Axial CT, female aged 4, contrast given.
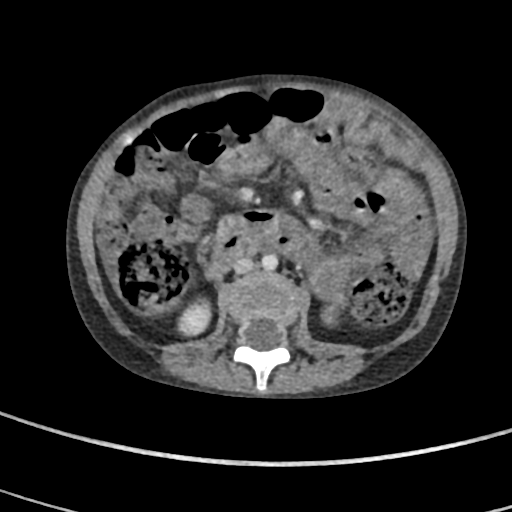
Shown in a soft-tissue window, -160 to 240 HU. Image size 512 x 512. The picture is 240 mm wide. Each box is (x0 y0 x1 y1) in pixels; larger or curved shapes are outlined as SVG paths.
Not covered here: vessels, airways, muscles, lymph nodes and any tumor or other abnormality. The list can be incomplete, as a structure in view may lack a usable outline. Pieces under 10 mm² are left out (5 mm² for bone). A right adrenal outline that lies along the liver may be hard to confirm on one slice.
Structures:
Small bowel at (180 192 213 224); outline M276 120L297 126L333 125L343 143L372 150L379 159L405 169L419 182L428 198L433 220L431 249L419 279L400 263L382 261L347 280L342 292V306H339L323 301L304 269L274 248L243 256L220 281L207 279L216 224L223 214L229 212L264 207L285 210L314 234L323 251L344 248L365 231L358 225L316 209L308 182L282 156L253 177L226 181L214 175V168L224 158L255 143Z. Large bowel at outline M285 86L313 87L372 115L413 150L420 170L407 167L375 144L347 142L343 138V122L295 123L281 117L275 118L256 139L224 155L211 167H202L184 155H176L171 162L177 192L168 194L155 190L151 193V200L159 208L192 223L199 231L195 241L184 245L192 269L191 285L179 306L167 315L141 318L132 314L110 285L95 240L98 207L108 170L117 153L143 127L186 104L242 89L266 95Z; outline M384 262L395 263L405 268L415 280V293L406 311L396 321L382 327H366L358 323L346 309L343 300L344 291L350 280Z. Right kidney at (176 296 211 335). Left kidney: (320 305 337 327). Bone: outline M241 346H246L258 352L270 351L282 347L287 350L289 358L287 361L276 364L270 370L265 380L264 389H259L256 372L253 367L246 362L237 361L234 359L235 351L237 348Z. Body surface (skin): outline M257 74L323 77L369 90L409 116L435 142L453 170L464 203L467 231L457 298L432 349L411 370L389 383L356 393L306 399L235 397L167 385L138 375L114 360L94 339L78 311L68 277L66 225L74 187L90 158L116 128L161 95L191 84Z.